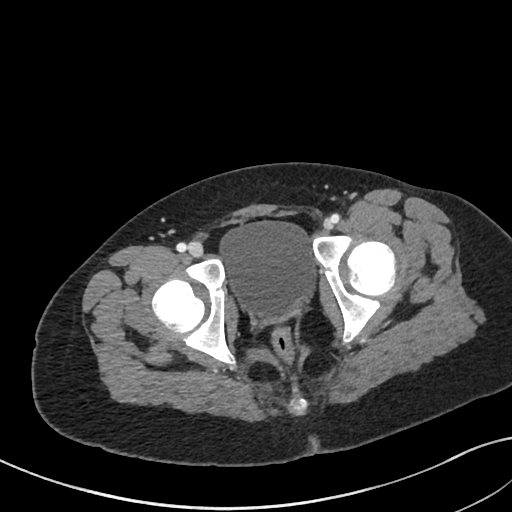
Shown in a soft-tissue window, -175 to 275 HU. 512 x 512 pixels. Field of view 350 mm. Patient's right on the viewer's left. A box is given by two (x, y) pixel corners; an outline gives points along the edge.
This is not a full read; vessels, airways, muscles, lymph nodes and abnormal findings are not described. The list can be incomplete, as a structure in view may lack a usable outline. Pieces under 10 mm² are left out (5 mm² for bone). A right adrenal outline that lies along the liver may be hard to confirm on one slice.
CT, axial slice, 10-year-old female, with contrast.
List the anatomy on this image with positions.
Bladder at outline (270, 221) (289, 222) (304, 230) (311, 243) (316, 280) (310, 294) (296, 308) (277, 317) (265, 318) (248, 313) (240, 305) (219, 244) (227, 232) (238, 226). Rectum: (271, 326)-(293, 364). Head of the right femur: (152, 280)-(204, 332). The head of the left femur is at (348, 241)-(395, 295). Remaining bones at outline (209, 259) (219, 260) (224, 270) (224, 279) (220, 286) (224, 293) (223, 331) (225, 344) (234, 359) (233, 363) (219, 360) (193, 348) (184, 339) (208, 319) (212, 303) (208, 288) (202, 282) (191, 277) (186, 269); (295, 399)-(306, 411); outline (325, 236) (347, 236) (351, 239) (341, 255) (337, 267) (344, 289) (349, 294) (375, 300) (379, 303) (379, 307) (349, 341) (344, 340) (342, 311) (326, 277) (325, 272) (330, 268) (325, 267) (318, 260) (313, 250) (313, 241) (318, 237). Body surface (skin): outline (278, 162) (315, 162) (358, 168) (415, 186) (448, 192) (471, 203) (510, 233) (511, 387) (365, 447) (250, 469) (178, 467) (118, 457) (74, 443) (55, 431) (35, 405) (30, 370) (38, 323) (62, 283) (122, 225) (165, 196) (217, 174).